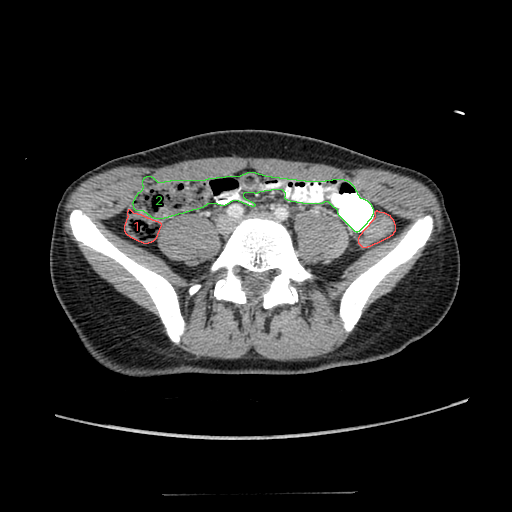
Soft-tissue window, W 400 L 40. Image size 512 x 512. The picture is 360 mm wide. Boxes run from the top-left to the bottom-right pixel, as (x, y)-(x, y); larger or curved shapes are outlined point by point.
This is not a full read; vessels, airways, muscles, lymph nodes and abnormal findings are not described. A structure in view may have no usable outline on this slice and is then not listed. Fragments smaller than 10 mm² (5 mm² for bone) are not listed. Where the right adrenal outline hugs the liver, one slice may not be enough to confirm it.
Axial CT image, female aged 16, with intravenous and oral contrast.
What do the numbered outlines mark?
1: large bowel
2: small bowel
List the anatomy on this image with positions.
- Large bowel: (124, 209)-(161, 243); (358, 210)-(395, 247); area 8.6 cm²
- Small bowel: outline (247, 172) (306, 181) (347, 180) (359, 196) (371, 204) (373, 214) (356, 232) (327, 201) (290, 201) (284, 198) (285, 193) (281, 189) (245, 192) (243, 196) (254, 206) (237, 200) (225, 205) (208, 203) (164, 218) (154, 218) (133, 208) (132, 202) (142, 189) (142, 180) (146, 176) (163, 182) (239, 176); area 33.0 cm²
- Bone: outline (75, 210) (79, 210) (88, 217) (100, 233) (122, 253) (160, 275) (171, 285) (183, 320) (183, 331) (176, 342) (168, 335) (167, 328) (143, 285) (119, 262) (76, 239) (70, 225) (70, 216); (190, 285)-(199, 294); outline (255, 217) (285, 229) (297, 260) (309, 274) (300, 281) (288, 279) (288, 286) (297, 292) (297, 300) (292, 303) (282, 302) (269, 308) (264, 307) (264, 295) (270, 290) (276, 276) (282, 272) (279, 268) (258, 272) (235, 264) (232, 267) (222, 265) (212, 269) (236, 227) (244, 220); (214, 273)-(245, 304); outline (426, 216) (431, 218) (432, 228) (425, 243) (409, 259) (396, 266) (379, 281) (368, 296) (353, 327) (349, 330) (346, 329) (344, 326) (345, 322) (340, 314) (340, 305) (346, 290) (360, 275) (387, 255) (418, 220)
- Body surface (skin): outline (222, 130) (270, 130) (316, 138) (409, 168) (429, 178) (441, 193) (459, 253) (457, 290) (443, 318) (428, 333) (392, 355) (309, 373) (175, 373) (138, 377) (114, 371) (96, 360) (81, 342) (52, 284) (50, 247) (56, 211) (63, 194) (80, 176) (110, 160)